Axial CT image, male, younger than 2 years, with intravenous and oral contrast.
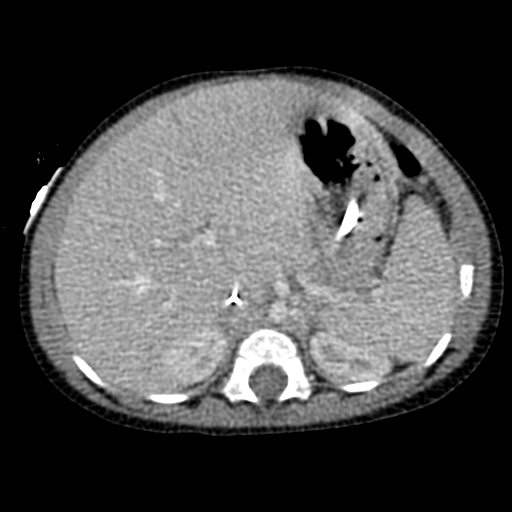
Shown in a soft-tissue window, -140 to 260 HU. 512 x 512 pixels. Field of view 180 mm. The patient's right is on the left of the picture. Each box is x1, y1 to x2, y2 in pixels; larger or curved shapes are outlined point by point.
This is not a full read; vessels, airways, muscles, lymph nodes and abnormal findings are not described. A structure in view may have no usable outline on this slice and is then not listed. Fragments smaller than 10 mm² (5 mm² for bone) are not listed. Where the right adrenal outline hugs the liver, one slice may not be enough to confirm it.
Anatomy:
Spinal canal at x1=250 y1=366 x2=284 y2=397. Liver at outline [252, 79, 304, 85, 343, 102, 379, 133, 400, 177, 374, 138, 354, 118, 326, 105, 303, 107, 293, 120, 291, 133, 311, 239, 300, 239, 293, 245, 292, 266, 270, 282, 267, 295, 260, 304, 241, 313, 222, 313, 213, 322, 184, 331, 163, 346, 159, 356, 162, 373, 172, 383, 185, 387, 156, 392, 117, 385, 78, 353, 66, 330, 56, 298, 56, 254, 72, 197, 100, 157, 144, 120, 200, 90]; about 68.0 cm² on this slice. The spleen is at outline [410, 195, 422, 197, 435, 212, 451, 253, 455, 276, 454, 304, 449, 323, 434, 348, 419, 360, 397, 359, 366, 349, 328, 331, 319, 320, 319, 311, 324, 307, 370, 302, 378, 296, 402, 208]; about 14.6 cm² on this slice. The stomach is at outline [314, 107, 334, 110, 359, 126, 377, 148, 388, 175, 391, 207, 383, 247, 369, 273, 348, 287, 328, 285, 320, 275, 317, 246, 296, 150, 294, 129, 297, 119, 304, 110]; about 15.7 cm² on this slice. Pancreas at x1=293 y1=243 x2=318 y2=283. The large intestine is at x1=390 y1=141 x2=423 y2=179. The right adrenal gland is at x1=218 y1=317 x2=231 y2=329. Left adrenal gland: x1=307 y1=317 x2=321 y2=333. Right kidney: outline [203, 328, 214, 328, 223, 334, 224, 348, 219, 362, 208, 376, 199, 381, 181, 383, 173, 380, 165, 372, 162, 364, 162, 357, 166, 348, 179, 337]; about 3.3 cm² on this slice. Left kidney at outline [318, 331, 330, 334, 367, 352, 387, 358, 392, 363, 390, 370, 381, 377, 367, 380, 346, 379, 328, 373, 316, 363, 310, 351, 310, 339]; about 3.1 cm² on this slice. Skeleton at outline [74, 356, 78, 356, 81, 358, 104, 384, 97, 383, 87, 376, 76, 363]; x1=149 y1=394 x2=186 y2=403; outline [262, 329, 283, 334, 294, 345, 295, 355, 299, 359, 303, 375, 308, 383, 309, 393, 305, 398, 292, 396, 281, 400, 279, 398, 288, 384, 288, 375, 280, 365, 267, 361, 255, 366, 248, 376, 248, 386, 256, 397, 256, 401, 232, 400, 224, 391, 234, 370, 236, 360, 240, 356, 239, 351, 242, 343, 254, 332]; x1=343 y1=380 x2=377 y2=391; x1=425 y1=333 x2=450 y2=365; x1=460 y1=265 x2=472 y2=296. The outer skin contour is at outline [275, 66, 324, 68, 373, 86, 420, 120, 470, 176, 489, 208, 503, 258, 503, 301, 491, 345, 474, 371, 443, 398, 408, 413, 360, 425, 293, 433, 213, 436, 156, 433, 106, 421, 64, 396, 48, 380, 28, 346, 20, 318, 18, 293, 24, 230, 40, 207, 51, 180, 80, 143, 102, 120, 131, 98, 183, 74].